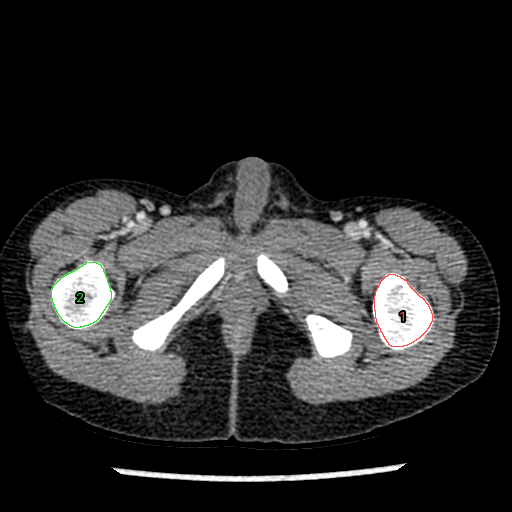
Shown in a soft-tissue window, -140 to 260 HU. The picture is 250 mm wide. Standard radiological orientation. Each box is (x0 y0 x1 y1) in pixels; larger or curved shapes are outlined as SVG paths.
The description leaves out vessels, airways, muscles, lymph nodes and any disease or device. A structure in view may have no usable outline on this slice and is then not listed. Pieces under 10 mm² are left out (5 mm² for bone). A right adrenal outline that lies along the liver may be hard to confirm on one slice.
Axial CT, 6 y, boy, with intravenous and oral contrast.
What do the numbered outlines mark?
1: upper left femur
2: upper right femur
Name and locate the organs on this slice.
Upper right femur: outline M86 262H96L101 265L110 287L111 299L96 321L88 325L73 327L64 322L58 315L52 302L51 289L61 277Z
Upper left femur: outline M388 274H395L406 280L425 300L432 313V321L427 330L419 338L403 346L389 345L375 318V291L380 281Z
Remaining bones: outline M220 258L223 259L224 264L222 276L180 316L158 348L154 350L144 349L134 342L132 338L134 330L173 309L196 279Z; outline M260 255H264L269 260L272 261L285 276L287 287L284 291L281 292L275 289L259 274L257 259Z; outline M311 314L325 318L347 330L352 335L347 351L333 357H323L319 354L306 320V318Z
Body surface (skin): outline M243 158H259L279 164L307 190L322 198H408L437 206L462 221L487 253L500 299L495 344L477 378L447 400L402 421L353 437L306 444L142 439L92 426L53 406L40 392L24 363L1 300V242L37 201L66 184L114 178L184 192L203 183L225 164Z